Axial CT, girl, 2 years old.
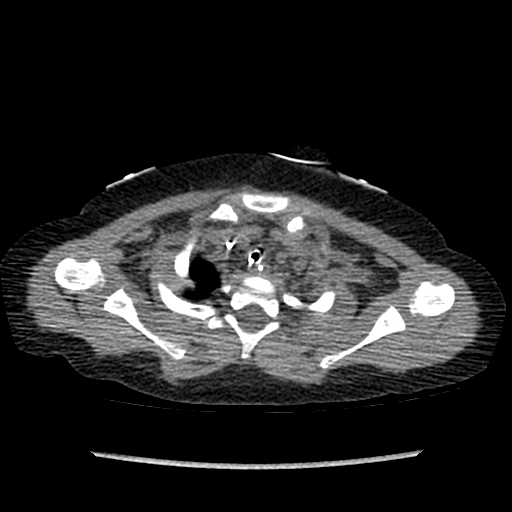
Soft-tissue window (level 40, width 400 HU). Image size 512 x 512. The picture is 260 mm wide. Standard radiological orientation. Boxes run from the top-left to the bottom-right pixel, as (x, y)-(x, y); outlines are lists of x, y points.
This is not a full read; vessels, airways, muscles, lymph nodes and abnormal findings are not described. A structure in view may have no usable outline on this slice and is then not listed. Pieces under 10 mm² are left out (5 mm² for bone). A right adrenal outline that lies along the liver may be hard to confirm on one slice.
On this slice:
[{"structure": "spinal canal", "location": ["(237, 305)-(267, 332)"]},
{"structure": "right lung", "location": ["(187, 260)-(218, 297)"]},
{"structure": "esophagus", "location": ["(249, 262)-(271, 275)"]},
{"structure": "skeleton", "location": ["(55, 258)-(103, 290)", "outline (119, 289) (121, 289) (131, 300) (138, 321) (142, 326) (151, 334) (156, 336) (159, 340) (169, 343) (181, 350) (184, 350) (182, 357) (174, 357) (126, 319) (116, 313) (112, 313) (104, 309) (104, 303) (108, 299) (108, 297)", "outline (159, 284) (162, 284) (181, 300) (190, 304) (207, 306) (213, 311) (213, 313) (202, 319) (199, 317) (180, 313) (169, 308) (161, 297) (158, 286)", "(174, 244)-(191, 276)", "(208, 318)-(221, 327)", "(211, 204)-(237, 220)", "(224, 287)-(229, 291)", "outline (227, 315) (232, 316) (235, 319) (237, 326) (242, 332) (246, 334) (256, 334) (263, 330) (268, 324) (272, 322) (276, 322) (277, 327) (266, 333) (256, 342) (250, 349) (248, 357) (242, 357) (243, 343) (236, 330) (225, 318)", "outline (235, 293) (248, 293) (252, 296) (263, 298) (268, 301) (273, 299) (277, 302) (277, 313) (274, 316) (269, 315) (264, 308) (255, 301) (251, 301) (235, 309) (231, 304) (233, 298) (232, 297)", "(243, 195)-(287, 211)", "(244, 277)-(272, 292)", "outline (326, 292) (332, 292) (334, 295) (331, 306) (323, 312) (314, 309) (308, 309) (305, 307) (298, 308) (288, 304) (283, 297) (285, 294) (296, 298) (299, 302) (303, 304) (311, 305)", "(287, 217)-(302, 231)", "outline (391, 306) (397, 311) (403, 320) (404, 329) (393, 331) (377, 339) (365, 343) (353, 351) (336, 359) (332, 363) (328, 363) (326, 367) (322, 367) (320, 365) (322, 360) (327, 356) (336, 356) (341, 352) (346, 351) (363, 341) (369, 335) (375, 323) (381, 315)", "(410, 282)-(454, 315)"]},
{"structure": "outer skin contour", "location": ["outline (287, 149) (322, 154) (347, 173) (391, 194) (422, 214) (451, 246) (489, 272) (502, 294) (504, 312) (491, 353) (476, 374) (443, 387) (352, 402) (292, 406) (195, 405) (157, 399) (117, 383) (88, 377) (61, 359) (35, 355) (19, 345) (1, 299) (0, 259) (1, 254) (24, 234) (76, 212) (111, 183) (140, 170) (219, 154)"]}]